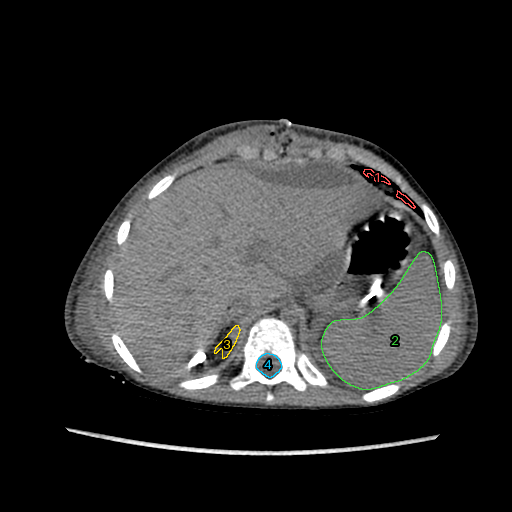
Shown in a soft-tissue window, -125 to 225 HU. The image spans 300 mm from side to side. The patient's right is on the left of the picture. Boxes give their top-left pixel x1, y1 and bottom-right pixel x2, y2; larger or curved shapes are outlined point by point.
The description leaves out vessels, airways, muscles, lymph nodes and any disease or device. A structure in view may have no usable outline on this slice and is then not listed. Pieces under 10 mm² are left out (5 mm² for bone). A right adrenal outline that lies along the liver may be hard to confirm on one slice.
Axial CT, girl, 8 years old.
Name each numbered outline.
1: left lung
2: spleen
3: right adrenal
4: vertebral canal
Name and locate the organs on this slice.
- Liver: outline [213, 167, 232, 167, 267, 182, 305, 190, 323, 190, 362, 182, 378, 193, 380, 201, 351, 226, 339, 247, 321, 257, 286, 292, 225, 322, 206, 345, 192, 352, 184, 375, 172, 380, 157, 379, 137, 362, 118, 329, 114, 289, 116, 269, 132, 229, 150, 205, 181, 178]; area 108.8 cm²
- Right adrenal: outline [235, 325, 238, 325, 240, 329, 238, 336, 227, 356, 222, 358, 222, 349, 221, 348, 216, 353, 214, 353, 215, 347]; area 1.4 cm²
- Vertebral canal: outline [265, 353, 275, 355, 281, 363, 281, 368, 279, 371, 271, 377, 266, 376, 256, 368, 256, 362, 258, 358]
- Stomach: outline [385, 204, 399, 208, 415, 222, 420, 233, 417, 249, 393, 286, 363, 314, 344, 317, 319, 312, 313, 301, 339, 280, 352, 230, 363, 218]; area 22.9 cm²
- Spleen: outline [421, 251, 428, 252, 433, 259, 441, 300, 441, 322, 429, 358, 417, 371, 401, 380, 371, 389, 350, 385, 331, 369, 323, 355, 321, 339, 325, 329, 334, 320, 360, 318, 370, 312, 393, 290]; area 33.1 cm²
- Left lung: x1=363 y1=169 x2=390 y2=184; x1=396 y1=190 x2=415 y2=208; area 1.1 cm²
- Bone: x1=104 y1=270 x2=113 y2=298; outline [114, 335, 116, 335, 122, 341, 138, 367, 138, 371, 132, 368, 118, 353, 112, 339]; x1=117 y1=221 x2=129 y2=243; x1=149 y1=176 x2=172 y2=198; outline [210, 375, 214, 375, 216, 377, 215, 381, 207, 387, 189, 389, 182, 385, 182, 383, 189, 380, 202, 378]; outline [265, 319, 279, 321, 288, 329, 295, 354, 293, 367, 305, 384, 303, 389, 297, 389, 284, 380, 273, 384, 255, 380, 237, 389, 232, 386, 232, 381, 242, 375, 246, 361, 244, 349, 251, 329] with a hole [264, 349, 275, 353, 282, 362, 282, 370, 271, 380, 265, 378, 254, 367, 258, 356]; outline [302, 355, 304, 355, 308, 361, 322, 375, 325, 380, 324, 385, 312, 384, 304, 377, 298, 366, 298, 361]; outline [389, 385, 397, 386, 397, 389, 392, 394, 372, 401, 368, 401, 364, 398, 366, 394]; x1=423 y1=206 x2=438 y2=233; x1=434 y1=324 x2=449 y2=355; x1=444 y1=261 x2=455 y2=288
- Body surface (skin): outline [242, 120, 288, 120, 356, 136, 388, 152, 411, 175, 449, 227, 467, 267, 475, 295, 475, 341, 463, 364, 452, 375, 402, 399, 365, 409, 236, 409, 179, 401, 145, 391, 92, 364, 76, 350, 64, 322, 66, 297, 88, 247, 114, 207, 147, 172, 179, 146, 211, 128]